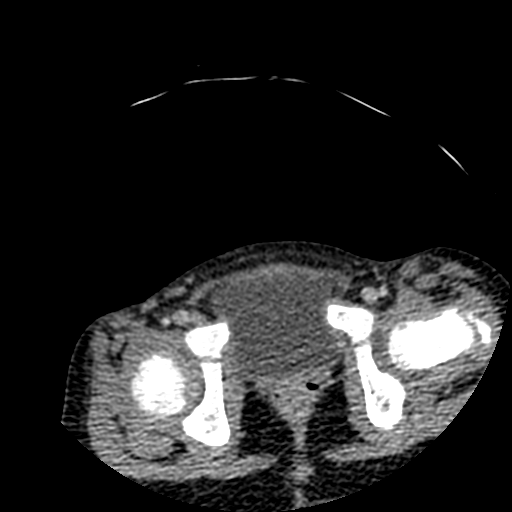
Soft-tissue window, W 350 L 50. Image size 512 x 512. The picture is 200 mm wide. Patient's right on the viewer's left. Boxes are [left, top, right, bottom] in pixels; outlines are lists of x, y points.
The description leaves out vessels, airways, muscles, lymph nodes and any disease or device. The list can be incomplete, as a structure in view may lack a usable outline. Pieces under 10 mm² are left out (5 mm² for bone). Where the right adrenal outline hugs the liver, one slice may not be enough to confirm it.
Transverse CT slice, girl aged 3, with intravenous and oral contrast.
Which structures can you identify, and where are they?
- Upper right femur: outline 158,353 169,353 179,357 187,367 190,379 189,394 183,408 175,415 166,418 153,417 141,411 136,406 130,392 131,379 137,365 146,357
- Bladder: outline 276,271 308,272 325,280 328,291 323,309 339,339 341,352 333,366 316,373 290,379 255,380 244,375 234,361 228,327 217,315 211,298 228,282
- Rectum: outline 312,377 317,378 321,382 321,390 302,429 297,430 275,407 268,397 266,389 277,383
- Upper left femur: outline 450,308 457,308 464,314 472,314 484,320 490,329 490,341 484,343 478,338 464,352 423,370 403,369 391,360 388,354 388,337 395,327 410,320 433,318
- Remaining bones: outline 203,362 220,364 223,408 229,426 228,440 221,445 207,445 188,435 183,428 182,421 202,402 205,395 206,383 201,365; [186, 323, 228, 357]; [327, 305, 373, 341]; outline 365,344 368,344 371,349 371,357 376,368 380,372 386,373 396,379 405,392 401,404 402,417 389,429 374,425 367,416 364,388 361,382 360,371 357,367 356,352 356,348
- Body surface (skin): outline 272,240 319,242 373,258 396,258 430,248 455,248 484,260 510,280 506,304 510,308 489,360 461,408 418,453 390,473 311,510 307,506 278,511 233,511 204,506 204,510 200,510 191,503 124,475 93,453 71,431 64,417 68,366 80,336 98,318 141,300 213,256 240,246